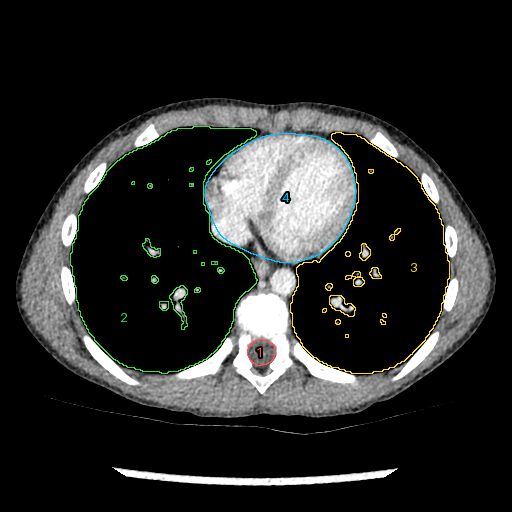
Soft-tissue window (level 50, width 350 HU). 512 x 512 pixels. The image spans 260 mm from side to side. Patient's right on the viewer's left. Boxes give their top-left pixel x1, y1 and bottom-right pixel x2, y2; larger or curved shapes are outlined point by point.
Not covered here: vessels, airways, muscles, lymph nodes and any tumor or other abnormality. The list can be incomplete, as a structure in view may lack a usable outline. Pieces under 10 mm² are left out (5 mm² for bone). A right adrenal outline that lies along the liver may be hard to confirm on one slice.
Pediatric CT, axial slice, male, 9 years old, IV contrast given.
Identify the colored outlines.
1: spinal canal
2: right lung
3: left lung
4: heart
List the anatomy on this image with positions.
The right lung is at outline [193, 126, 251, 128, 256, 131, 254, 137, 225, 154, 207, 173, 203, 182, 203, 203, 209, 213, 212, 236, 242, 252, 249, 259, 257, 280, 235, 304, 229, 332, 206, 359, 178, 371, 142, 371, 113, 359, 88, 332, 76, 300, 70, 265, 72, 243, 84, 201, 117, 160, 171, 130] with a hole [146, 238, 151, 247, 160, 249, 158, 256, 151, 256, 143, 247] with a hole [181, 285, 187, 290, 180, 302, 187, 324, 183, 329, 181, 316, 169, 297]. Heart: outline [277, 133, 312, 135, 329, 141, 346, 157, 355, 183, 351, 213, 340, 235, 321, 253, 295, 262, 267, 259, 227, 241, 217, 231, 205, 199, 208, 178, 228, 155, 252, 140]. The spinal canal is at x1=247 y1=339 x2=275 y2=365. The esophagus is at x1=254 y1=261 x2=270 y2=278. Left lung: outline [335, 132, 364, 138, 417, 177, 439, 213, 449, 261, 449, 278, 441, 311, 425, 340, 404, 361, 372, 373, 351, 373, 319, 361, 302, 346, 292, 326, 290, 303, 298, 285, 296, 267, 303, 262, 318, 262, 340, 240, 358, 201, 356, 174, 348, 156, 331, 139] with a hole [363, 243, 370, 250, 364, 260, 359, 256] with a hole [331, 295, 340, 295, 345, 304, 350, 303, 355, 308, 354, 314, 349, 316, 333, 308, 329, 303]. The bones are at x1=61 y1=215 x2=75 y2=245; x1=61 y1=268 x2=75 y2=302; x1=84 y1=164 x2=105 y2=191; outline [86, 336, 136, 383, 127, 383, 108, 371, 90, 353, 84, 342, 84, 338]; x1=136 y1=125 x2=157 y2=145; outline [227, 339, 231, 341, 231, 349, 221, 361, 219, 367, 214, 373, 192, 378, 179, 377, 179, 374, 181, 372, 196, 366, 210, 358]; outline [258, 294, 274, 294, 285, 304, 287, 324, 284, 335, 289, 346, 288, 357, 291, 361, 291, 364, 262, 393, 239, 373, 234, 365, 234, 360, 239, 352, 240, 337, 245, 334, 250, 337, 246, 352, 251, 367, 261, 376, 272, 371, 270, 364, 276, 356, 275, 344, 269, 337, 256, 335, 245, 329, 238, 320, 238, 309, 241, 303, 249, 296]; outline [296, 344, 298, 344, 312, 358, 321, 364, 349, 374, 353, 376, 354, 380, 351, 383, 341, 383, 322, 379, 313, 375, 305, 364, 294, 354, 293, 349]; x1=371 y1=133 x2=397 y2=156; outline [435, 333, 437, 333, 438, 335, 437, 341, 430, 352, 413, 369, 403, 376, 395, 379, 396, 376, 416, 352, 430, 336]; x1=422 y1=174 x2=438 y2=201; x1=444 y1=279 x2=458 y2=310; x1=446 y1=226 x2=457 y2=256. The skin surface is at outline [201, 98, 343, 106, 387, 122, 424, 150, 471, 210, 487, 239, 494, 262, 495, 284, 491, 302, 480, 324, 463, 345, 393, 397, 357, 413, 334, 417, 196, 417, 135, 403, 81, 377, 57, 361, 30, 332, 16, 300, 20, 262, 41, 215, 76, 164, 113, 130, 155, 108].